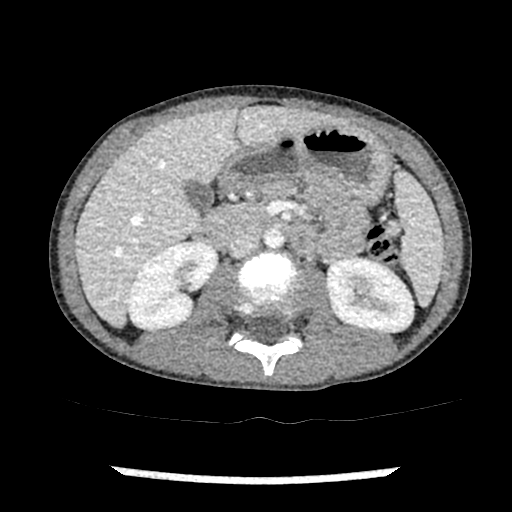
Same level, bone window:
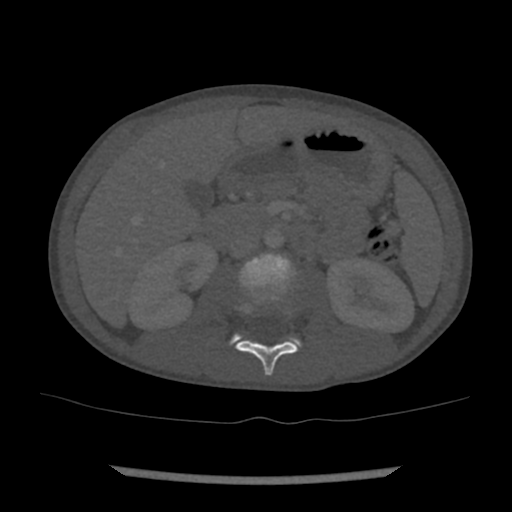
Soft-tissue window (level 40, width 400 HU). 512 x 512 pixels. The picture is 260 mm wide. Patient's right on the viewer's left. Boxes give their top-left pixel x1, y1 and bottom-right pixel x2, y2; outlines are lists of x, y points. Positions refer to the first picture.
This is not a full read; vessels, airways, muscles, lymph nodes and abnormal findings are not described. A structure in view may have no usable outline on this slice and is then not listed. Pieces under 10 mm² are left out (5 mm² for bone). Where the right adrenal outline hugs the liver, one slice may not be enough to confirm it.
CT, axial slice, 9 y, boy, IV contrast given.
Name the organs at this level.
Liver, gallbladder, spleen, stomach, pancreas, duodenum, small intestine, large intestine, right kidney and left kidney.
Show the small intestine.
At x1=256 y1=179 x2=295 y2=199; outline [306, 164, 336, 180, 366, 208, 369, 219, 363, 232, 363, 250, 360, 253, 341, 258, 308, 253, 312, 225, 316, 225, 322, 232, 326, 223, 324, 217, 314, 210, 304, 197, 303, 168].
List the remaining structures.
Liver: outline [254, 106, 308, 109, 350, 122, 285, 131, 264, 143, 241, 144, 226, 157, 210, 181, 184, 177, 180, 181, 181, 196, 199, 215, 197, 223, 185, 238, 155, 252, 139, 267, 126, 299, 125, 324, 116, 327, 107, 322, 86, 296, 75, 252, 82, 212, 100, 178, 131, 144, 160, 124, 206, 112]
Gallbladder: x1=182 y1=179 x2=214 y2=211
Spleen: outline [398, 170, 411, 174, 423, 187, 433, 204, 442, 231, 442, 270, 433, 297, 423, 307, 419, 304, 410, 278, 401, 265, 404, 232, 398, 217, 393, 185, 393, 177]
Stomach: outline [320, 127, 364, 129, 384, 144, 391, 158, 391, 168, 383, 193, 375, 204, 365, 203, 337, 178, 306, 161, 299, 173, 278, 178, 240, 180, 226, 172, 230, 160, 269, 144, 282, 134]
Pancreas: x1=203 y1=203 x2=273 y2=237
Duodenum: outline [202, 223, 216, 229, 224, 235, 226, 238, 226, 243, 221, 249, 216, 249, 208, 243, 199, 241, 192, 237, 192, 233, 195, 228]; x1=217 y1=174 x2=239 y2=198; outline [274, 221, 301, 222, 307, 225, 309, 227, 309, 239, 306, 250, 303, 253, 300, 252, 290, 243, 283, 233, 274, 227, 270, 227, 269, 224]
Large intestine: x1=365 y1=222 x2=399 y2=265
Right kidney: outline [185, 242, 206, 244, 217, 255, 214, 271, 200, 288, 193, 291, 185, 287, 179, 288, 192, 300, 189, 316, 184, 322, 168, 328, 147, 330, 136, 326, 128, 309, 136, 276, 155, 254]
Left kidney: outline [347, 258, 360, 258, 380, 264, 403, 282, 414, 303, 414, 316, 407, 328, 398, 332, 382, 332, 346, 323, 336, 316, 331, 306, 327, 271, 333, 263]
Skeleton: outline [236, 334, 238, 334, 245, 340, 257, 342, 266, 346, 273, 346, 289, 338, 296, 338, 300, 342, 300, 346, 293, 353, 284, 354, 280, 356, 276, 360, 272, 372, 268, 375, 264, 372, 263, 366, 257, 357, 251, 353, 238, 350, 231, 343, 232, 337]; x1=239 y1=253 x2=295 y2=300; x1=243 y1=305 x2=249 y2=311
Outer skin contour: outline [245, 84, 303, 88, 372, 106, 419, 134, 451, 175, 465, 206, 470, 229, 471, 269, 467, 292, 446, 329, 401, 367, 372, 379, 306, 391, 189, 383, 146, 373, 112, 359, 87, 341, 60, 308, 50, 277, 50, 230, 62, 190, 91, 146, 111, 126, 138, 110, 196, 90]